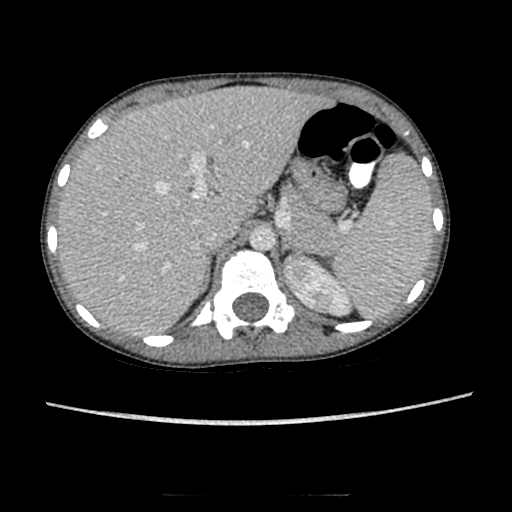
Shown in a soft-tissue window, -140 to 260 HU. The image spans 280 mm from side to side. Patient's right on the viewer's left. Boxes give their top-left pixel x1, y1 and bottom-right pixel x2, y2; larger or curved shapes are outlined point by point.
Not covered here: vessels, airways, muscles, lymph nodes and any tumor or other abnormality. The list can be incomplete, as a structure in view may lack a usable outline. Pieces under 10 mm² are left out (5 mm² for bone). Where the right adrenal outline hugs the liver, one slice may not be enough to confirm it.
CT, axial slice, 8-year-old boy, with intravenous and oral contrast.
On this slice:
The vertebral canal is at outline [248, 293, 259, 294, 269, 303, 266, 313, 261, 318, 252, 321, 248, 321, 238, 316, 233, 308, 233, 304, 235, 301, 240, 296]. Liver: outline [238, 86, 264, 86, 323, 96, 337, 104, 317, 111, 304, 121, 298, 142, 277, 179, 259, 197, 234, 235, 211, 254, 205, 288, 180, 317, 165, 325, 135, 332, 106, 324, 77, 298, 62, 268, 59, 216, 74, 164, 124, 110]; area 120.7 cm². Spleen at outline [393, 151, 411, 156, 425, 181, 431, 207, 431, 238, 423, 266, 402, 298, 385, 315, 369, 319, 359, 313, 350, 292, 333, 272, 330, 256, 360, 218, 376, 184, 380, 163]; area 31.8 cm². The stomach is at outline [296, 157, 301, 157, 310, 161, 346, 188, 348, 193, 347, 201, 340, 211, 329, 212, 319, 209, 300, 193, 294, 183, 291, 173, 291, 163]; area 5.9 cm². Pancreas at outline [285, 185, 290, 186, 304, 200, 332, 221, 336, 234, 329, 251, 321, 253, 298, 251, 290, 249, 282, 243, 282, 236, 290, 226, 292, 220, 283, 194, 283, 187]; area 7.0 cm². Large bowel at outline [341, 103, 355, 106, 382, 119, 391, 127, 396, 137, 395, 144, 376, 163, 373, 177, 361, 191, 355, 191, 331, 161, 310, 158, 298, 150, 308, 120, 322, 112, 334, 110]; area 15.5 cm². Left kidney: outline [291, 253, 310, 257, 333, 275, 350, 300, 351, 310, 347, 314, 332, 315, 307, 307, 289, 290, 282, 277, 282, 266, 285, 256]; area 8.3 cm². The bone is at x1=47 y1=227 x2=57 y2=251; x1=58 y1=164 x2=70 y2=185; x1=76 y1=305 x2=98 y2=327; x1=88 y1=119 x2=107 y2=138; x1=144 y1=335 x2=172 y2=346; outline [240, 251, 259, 252, 269, 261, 277, 287, 294, 312, 283, 331, 276, 332, 267, 324, 256, 324, 267, 313, 269, 302, 263, 294, 255, 291, 242, 293, 232, 302, 234, 314, 246, 324, 234, 327, 230, 338, 226, 339, 220, 334, 216, 326, 217, 322, 213, 318, 206, 323, 194, 323, 206, 302, 209, 302, 210, 310, 214, 311, 214, 296, 222, 286, 222, 269, 226, 262]; x1=336 y1=320 x2=371 y2=332; x1=407 y1=280 x2=424 y2=302; x1=421 y1=157 x2=431 y2=176; x1=433 y1=208 x2=443 y2=230. The body surface (skin) is at outline [215, 72, 301, 72, 355, 80, 388, 97, 417, 126, 431, 148, 443, 178, 449, 206, 449, 241, 433, 292, 400, 327, 355, 351, 324, 360, 248, 363, 175, 371, 126, 357, 100, 345, 67, 316, 48, 279, 40, 243, 46, 190, 62, 152, 86, 120, 124, 90, 159, 78].